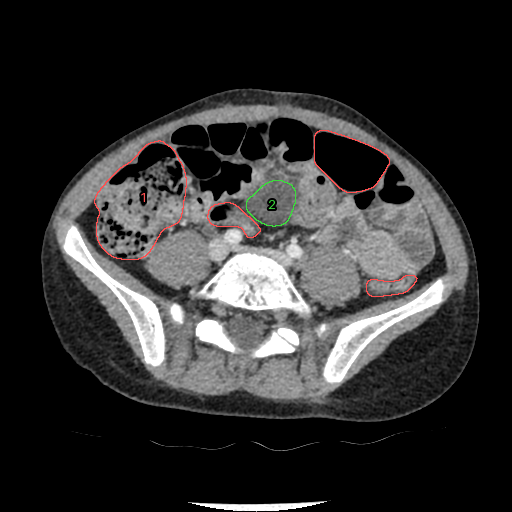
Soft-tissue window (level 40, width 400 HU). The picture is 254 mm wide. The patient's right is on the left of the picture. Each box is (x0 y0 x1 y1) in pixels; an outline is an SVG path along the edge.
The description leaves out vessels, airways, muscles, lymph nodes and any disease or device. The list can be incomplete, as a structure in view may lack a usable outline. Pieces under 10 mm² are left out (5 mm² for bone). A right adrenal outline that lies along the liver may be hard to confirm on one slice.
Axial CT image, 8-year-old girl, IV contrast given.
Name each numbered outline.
1: large intestine
2: urinary bladder
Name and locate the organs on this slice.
- Large intestine: outline M158 140L175 151L185 172L181 217L160 233L145 256L138 259L113 257L97 240L99 211L94 203L95 196L120 167L146 144Z; outline M224 202H230L238 206L258 225L260 231L253 237H247L240 227L216 226L211 224L207 218L208 210L214 204Z; outline M319 130H328L347 136L386 154L389 164L377 183L371 188L356 192H346L339 188L314 162V135Z; (366 275 417 296)
- Small intestine: outline M277 116L298 118L310 126L313 142L311 161L339 192L353 194L373 189L393 162L415 192L431 228L435 247L431 260L417 272L383 279L368 275L350 248L316 243L321 231L319 227L308 229L290 223L298 199L299 179L278 162L247 197L216 201L206 209L207 220L204 223H192L189 200L197 184L168 140L170 133L187 123L262 121Z
- Urinary bladder: (246 180 295 226)
- Bones: outline M72 226L76 228L96 263L110 277L130 290L146 297L155 305L164 338L163 359L158 365L147 363L144 359L142 346L132 318L118 297L93 272L64 249L65 237Z; (170 304 181 322); outline M206 319L214 320L222 327V332L234 347L233 351L224 349L214 343L204 341L196 335L197 325L201 321Z; outline M244 253L270 258L280 265L307 306V311L292 307L250 309L201 293L227 262L236 255Z; outline M281 327L290 329L297 335L298 343L296 345L293 343L291 344L294 348L293 351L286 353H271L264 356L255 355V352L271 338L274 332L276 333L278 329Z; outline M438 280H441L443 285L441 300L438 303L408 315L380 332L360 351L340 381L330 382L326 379L324 369L343 328L358 320L376 316L405 305L421 295Z
- Skin surface: outline M243 88L316 94L353 108L426 168L457 209L469 234L477 268V331L471 354L457 379L426 406L402 417L371 422L319 418L264 419L157 407L132 400L105 386L77 364L58 340L43 293L41 248L48 219L65 186L95 155L130 132L212 94Z